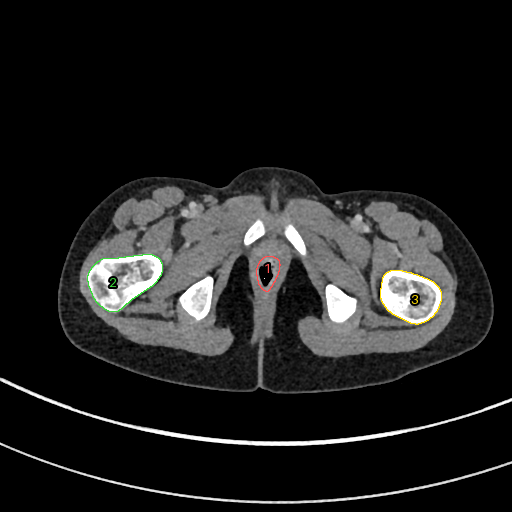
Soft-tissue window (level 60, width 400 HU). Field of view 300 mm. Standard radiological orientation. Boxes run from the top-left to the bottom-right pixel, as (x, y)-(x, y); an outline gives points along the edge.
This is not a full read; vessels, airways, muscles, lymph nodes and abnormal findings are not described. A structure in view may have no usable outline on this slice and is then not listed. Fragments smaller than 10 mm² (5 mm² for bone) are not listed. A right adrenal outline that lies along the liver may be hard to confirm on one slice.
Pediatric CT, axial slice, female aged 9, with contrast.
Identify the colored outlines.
1: rectum
2: upper right femur
3: upper left femur
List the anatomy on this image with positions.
| Structure | Location |
|---|---|
| Rectum | (256, 256)-(280, 291) |
| Upper right femur | outline (142, 254) (152, 254) (160, 259) (162, 272) (157, 281) (118, 311) (104, 309) (95, 301) (88, 286) (87, 275) (91, 267) (102, 258) |
| Upper left femur | outline (390, 270) (402, 270) (417, 274) (433, 281) (439, 287) (441, 301) (432, 317) (424, 322) (415, 324) (392, 314) (386, 309) (380, 298) (380, 288) (383, 275) |
| Remaining bones | (180, 278)-(213, 318); (244, 222)-(263, 243); (286, 226)-(305, 253); (326, 285)-(355, 321) |
| Body surface (skin) | outline (258, 167) (294, 170) (329, 192) (404, 192) (438, 207) (467, 238) (489, 280) (493, 316) (484, 338) (458, 357) (396, 381) (327, 393) (232, 392) (175, 385) (106, 363) (83, 352) (70, 341) (58, 314) (60, 275) (78, 229) (105, 198) (122, 185) (139, 178) (166, 176) (219, 186) |